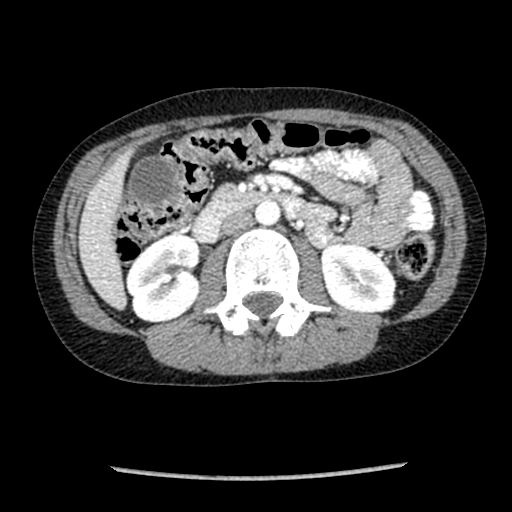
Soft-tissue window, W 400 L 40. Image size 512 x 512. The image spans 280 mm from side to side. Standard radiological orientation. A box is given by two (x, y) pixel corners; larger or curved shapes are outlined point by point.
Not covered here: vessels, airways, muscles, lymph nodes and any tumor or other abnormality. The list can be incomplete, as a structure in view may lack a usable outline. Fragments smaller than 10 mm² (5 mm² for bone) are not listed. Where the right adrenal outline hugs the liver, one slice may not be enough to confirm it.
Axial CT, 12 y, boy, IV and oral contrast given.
Structures:
The liver is at outline (131, 148) (133, 151) (123, 173) (121, 195) (111, 219) (113, 243) (126, 301) (122, 309) (117, 309) (107, 303) (90, 283) (80, 255) (79, 236) (84, 208) (94, 185) (111, 165). Large intestine at outline (254, 119) (307, 122) (336, 128) (362, 126) (369, 132) (369, 142) (349, 147) (319, 146) (301, 152) (279, 152) (261, 158) (251, 169) (240, 168) (222, 158) (214, 160) (209, 166) (208, 191) (190, 214) (187, 225) (183, 229) (168, 229) (159, 236) (148, 238) (136, 258) (123, 267) (116, 244) (116, 221) (124, 191) (140, 206) (154, 207) (171, 200) (178, 190) (175, 164) (160, 151) (162, 146) (201, 128) (242, 129); (396, 233)-(434, 280). Right kidney at outline (174, 234) (191, 238) (197, 246) (198, 258) (192, 270) (198, 281) (197, 296) (179, 315) (166, 321) (149, 321) (141, 318) (132, 306) (134, 298) (127, 287) (128, 272) (150, 245). Gallbladder at (129, 156)-(178, 205). Duodenum: outline (272, 192) (288, 194) (304, 201) (299, 206) (293, 220) (286, 217) (284, 210) (278, 201) (273, 198) (267, 198) (248, 209) (227, 214) (222, 220) (219, 236) (215, 241) (203, 243) (192, 236) (191, 232) (194, 222) (207, 204) (226, 201) (240, 202). Pancreas: (212, 183)-(257, 199). Small intestine at outline (377, 138) (399, 151) (413, 188) (428, 195) (434, 217) (433, 227) (408, 233) (393, 249) (347, 242) (314, 247) (304, 232) (305, 222) (301, 216) (304, 207) (318, 204) (332, 208) (336, 216) (326, 229) (338, 236) (346, 234) (354, 216) (352, 208) (347, 203) (327, 197) (292, 173) (270, 170) (268, 163) (277, 158) (311, 156) (321, 151) (367, 148). The left kidney is at outline (337, 244) (366, 248) (384, 264) (394, 280) (394, 302) (389, 308) (380, 312) (353, 311) (331, 298) (324, 281) (321, 255) (326, 248). Skeleton: outline (258, 229) (272, 230) (289, 242) (299, 267) (296, 284) (299, 295) (310, 304) (330, 309) (311, 310) (293, 335) (282, 335) (276, 329) (281, 314) (270, 316) (283, 302) (283, 297) (276, 291) (252, 291) (242, 298) (242, 305) (258, 318) (249, 318) (248, 327) (241, 334) (226, 329) (215, 311) (206, 311) (216, 307) (226, 296) (226, 267) (234, 242) (243, 234). Outer skin contour: outline (270, 86) (331, 88) (387, 102) (419, 119) (459, 159) (481, 202) (486, 247) (479, 283) (454, 331) (438, 349) (413, 365) (389, 373) (334, 381) (158, 385) (116, 379) (81, 362) (52, 328) (38, 295) (32, 264) (36, 216) (60, 165) (80, 142) (102, 126) (158, 100) (208, 88).